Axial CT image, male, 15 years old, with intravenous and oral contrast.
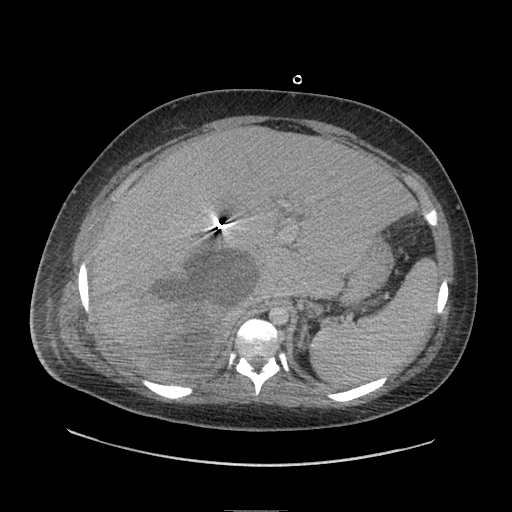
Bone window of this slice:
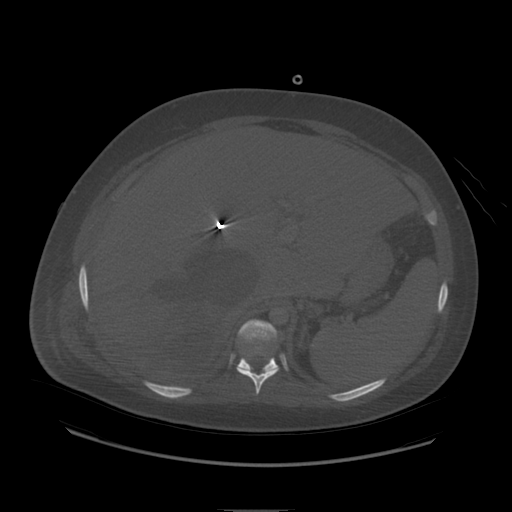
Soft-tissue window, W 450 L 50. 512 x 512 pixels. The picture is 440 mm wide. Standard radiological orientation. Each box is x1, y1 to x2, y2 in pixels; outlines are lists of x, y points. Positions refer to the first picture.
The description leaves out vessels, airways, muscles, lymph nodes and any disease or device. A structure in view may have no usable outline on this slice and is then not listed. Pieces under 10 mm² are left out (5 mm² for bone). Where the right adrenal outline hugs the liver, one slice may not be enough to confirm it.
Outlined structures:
- Spinal canal: outline [258, 354, 262, 355, 265, 361, 262, 367, 254, 367, 250, 362, 250, 357]
- Liver: outline [250, 126, 318, 136, 360, 152, 410, 191, 417, 210, 390, 223, 372, 239, 334, 297, 325, 300, 267, 297, 237, 318, 216, 359, 201, 378, 193, 383, 156, 381, 125, 360, 100, 327, 90, 293, 90, 270, 98, 236, 122, 197, 165, 156, 205, 136]
- Spleen: outline [424, 257, 435, 262, 436, 291, 429, 320, 411, 354, 392, 372, 376, 379, 348, 387, 325, 381, 310, 362, 310, 348, 320, 330, 320, 323, 333, 317, 351, 322, 369, 317, 397, 294, 408, 271]
- Stomach: outline [378, 237, 383, 239, 393, 257, 393, 265, 387, 279, 378, 289, 364, 299, 346, 306, 338, 305, 352, 273]
- Left adrenal gland: outline [304, 318, 307, 321, 307, 331, 310, 341, 304, 348, 301, 348, 300, 335]
- Skeleton: outline [83, 264, 86, 269, 88, 285, 87, 309, 84, 307, 82, 303, 78, 287, 78, 275, 80, 268]; outline [145, 381, 160, 385, 173, 385, 183, 388, 189, 388, 191, 391, 188, 394, 183, 395, 181, 397, 169, 398, 160, 395, 150, 389, 144, 383]; x1=230 y1=354 x2=234 y2=363; outline [243, 357, 252, 368, 251, 371, 257, 374, 259, 374, 262, 371, 263, 367, 271, 357, 275, 360, 279, 368, 273, 375, 263, 382, 257, 394, 255, 392, 255, 386, 253, 381, 246, 375, 241, 374, 236, 369, 236, 366, 240, 359]; outline [251, 319, 262, 320, 270, 323, 277, 332, 276, 337, 271, 338, 267, 342, 264, 340, 260, 340, 260, 343, 257, 343, 257, 339, 255, 339, 253, 343, 246, 342, 242, 338, 240, 339, 238, 335, 240, 327, 245, 322]; x1=255 y1=346 x2=261 y2=349; x1=280 y1=354 x2=287 y2=370; outline [382, 378, 385, 378, 385, 380, 378, 388, 366, 394, 355, 397, 353, 399, 347, 401, 338, 401, 329, 396, 330, 394, 344, 392]; x1=426 y1=210 x2=436 y2=224; outline [443, 282, 445, 282, 447, 286, 447, 298, 442, 310, 439, 312, 437, 310, 437, 298, 440, 287]
- Outer skin contour: outline [230, 88, 296, 90, 372, 106, 410, 128, 443, 166, 465, 210, 473, 236, 477, 258, 477, 299, 469, 337, 459, 361, 440, 386, 420, 401, 370, 421, 341, 427, 230, 431, 174, 423, 127, 411, 61, 383, 41, 364, 30, 335, 30, 302, 40, 259, 64, 200, 110, 142, 142, 115, 183, 96]